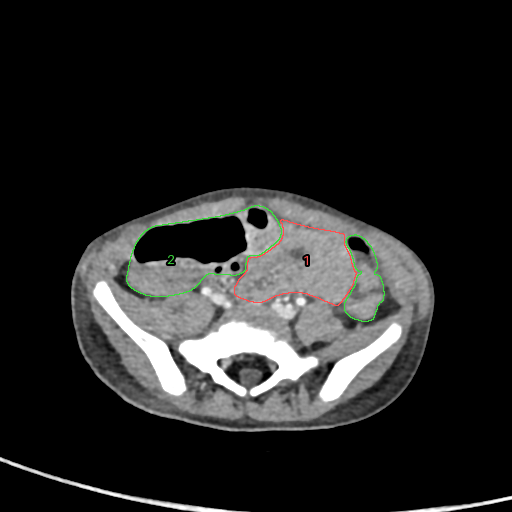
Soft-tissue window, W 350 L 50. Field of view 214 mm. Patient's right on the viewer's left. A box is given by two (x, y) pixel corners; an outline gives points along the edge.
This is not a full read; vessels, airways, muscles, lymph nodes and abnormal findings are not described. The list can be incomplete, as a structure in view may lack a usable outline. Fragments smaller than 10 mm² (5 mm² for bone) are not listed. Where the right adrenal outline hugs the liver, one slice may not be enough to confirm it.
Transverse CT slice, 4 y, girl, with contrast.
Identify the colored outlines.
1: small intestine
2: large intestine
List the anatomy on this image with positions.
Small intestine: outline (281, 219) (344, 234) (344, 244) (356, 274) (351, 288) (338, 305) (301, 292) (283, 293) (262, 302) (248, 301) (234, 294) (234, 286) (247, 269) (248, 258) (263, 254) (281, 239)
Large intestine: outline (254, 205) (272, 212) (281, 234) (264, 252) (248, 256) (243, 272) (236, 275) (209, 273) (191, 290) (168, 296) (145, 295) (128, 285) (126, 275) (132, 250) (148, 228) (224, 215); (344, 234)-(384, 321)
Skeleton: outline (102, 281) (105, 282) (125, 315) (140, 329) (161, 340) (166, 345) (183, 378) (185, 389) (180, 394) (170, 393) (162, 387) (146, 353) (95, 297) (93, 293) (94, 289); outline (233, 321) (265, 330) (275, 341) (284, 341) (298, 357) (303, 359) (313, 357) (317, 363) (294, 380) (281, 379) (270, 388) (252, 395) (250, 391) (266, 381) (279, 367) (278, 364) (266, 355) (253, 351) (218, 358) (216, 365) (232, 381) (245, 389) (245, 393) (240, 395) (216, 382) (210, 373) (189, 362) (179, 350) (180, 345) (186, 340) (200, 340); outline (394, 323) (400, 327) (399, 337) (364, 365) (336, 398) (325, 401) (320, 396) (320, 392) (334, 366) (341, 359) (370, 345)
Outer skin contour: outline (235, 187) (283, 190) (324, 202) (391, 234) (409, 247) (425, 266) (434, 294) (425, 349) (407, 386) (380, 411) (353, 423) (319, 430) (215, 430) (159, 417) (131, 405) (104, 384) (86, 362) (74, 332) (70, 303) (74, 272) (86, 248) (116, 226) (200, 194)